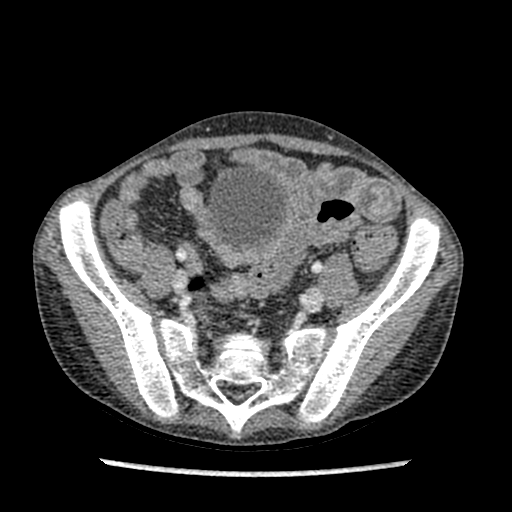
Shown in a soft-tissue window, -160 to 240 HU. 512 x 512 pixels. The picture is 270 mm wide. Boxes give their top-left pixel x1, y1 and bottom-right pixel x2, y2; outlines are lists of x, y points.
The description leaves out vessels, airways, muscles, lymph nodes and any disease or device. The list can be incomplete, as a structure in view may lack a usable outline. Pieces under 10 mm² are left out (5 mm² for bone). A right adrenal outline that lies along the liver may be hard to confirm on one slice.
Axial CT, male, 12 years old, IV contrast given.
Structures:
The small bowel is at outline [192, 149, 202, 152, 206, 160, 203, 165, 205, 176, 199, 182, 198, 190, 203, 194, 212, 226, 222, 242, 234, 252, 253, 254, 270, 249, 285, 235, 293, 218, 292, 195, 284, 180, 270, 169, 233, 162, 230, 154, 235, 149, 272, 151, 300, 160, 310, 170, 319, 163, 329, 163, 334, 167, 342, 165, 360, 170, 371, 178, 381, 178, 399, 193, 399, 212, 389, 221, 362, 221, 343, 241, 310, 247, 280, 290, 264, 297, 248, 295, 238, 300, 219, 302, 210, 295, 217, 279, 225, 272, 237, 272, 240, 266, 229, 268, 198, 237, 194, 220, 180, 200, 181, 187, 176, 178, 170, 173, 152, 176, 133, 204, 136, 225, 149, 243, 145, 259, 135, 273, 126, 271, 116, 263, 101, 235, 104, 204, 114, 197, 123, 179, 144, 162, 165, 159, 174, 152]; outline [184, 239, 190, 242, 195, 248, 202, 263, 202, 267, 200, 270, 186, 269, 184, 265, 189, 258, 182, 247, 182, 240]. Large bowel at outline [195, 272, 204, 272, 211, 277, 211, 285, 207, 296, 208, 308, 205, 310, 201, 310, 198, 308, 196, 298, 187, 292, 185, 288, 188, 277]; outline [374, 224, 390, 226, 396, 233, 396, 245, 388, 263, 382, 269, 373, 272, 363, 272, 352, 253, 351, 241, 353, 236, 362, 227]. Bladder at outline [236, 167, 268, 170, 283, 181, 289, 192, 291, 214, 287, 226, 281, 236, 265, 249, 248, 252, 232, 247, 220, 235, 210, 214, 209, 197, 216, 179, 224, 171]. The bone is at outline [77, 201, 82, 201, 89, 208, 94, 242, 109, 277, 128, 301, 151, 317, 157, 351, 168, 372, 177, 404, 173, 415, 160, 416, 148, 405, 135, 380, 116, 319, 81, 279, 67, 257, 61, 235, 60, 210]; outline [163, 320, 172, 320, 190, 328, 193, 334, 191, 343, 197, 349, 197, 357, 216, 375, 222, 368, 220, 356, 228, 349, 224, 346, 233, 336, 250, 336, 259, 345, 263, 358, 260, 366, 273, 374, 288, 355, 285, 339, 291, 330, 321, 329, 325, 335, 320, 349, 310, 358, 308, 374, 296, 394, 286, 402, 256, 411, 238, 431, 219, 410, 181, 391, 168, 360, 161, 330] with a hole [220, 378, 240, 383, 258, 381, 262, 387, 235, 406, 216, 387, 215, 382]; outline [418, 218, 425, 218, 439, 232, 437, 251, 426, 276, 417, 289, 372, 332, 335, 406, 320, 420, 306, 421, 300, 410, 301, 404, 336, 338, 336, 328, 365, 311, 385, 289, 401, 261, 410, 227]. Body surface (skin) at outline [238, 111, 297, 115, 355, 140, 386, 162, 443, 213, 459, 240, 463, 257, 459, 295, 447, 343, 436, 367, 413, 394, 381, 413, 328, 435, 257, 447, 216, 445, 161, 433, 131, 421, 85, 394, 65, 374, 48, 344, 38, 311, 33, 272, 33, 246, 37, 231, 62, 193, 99, 176, 194, 122].